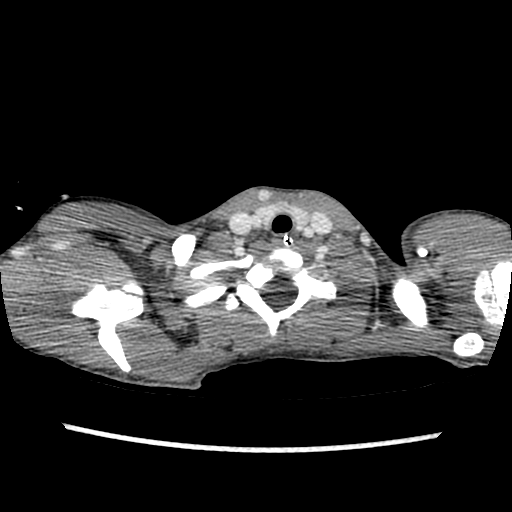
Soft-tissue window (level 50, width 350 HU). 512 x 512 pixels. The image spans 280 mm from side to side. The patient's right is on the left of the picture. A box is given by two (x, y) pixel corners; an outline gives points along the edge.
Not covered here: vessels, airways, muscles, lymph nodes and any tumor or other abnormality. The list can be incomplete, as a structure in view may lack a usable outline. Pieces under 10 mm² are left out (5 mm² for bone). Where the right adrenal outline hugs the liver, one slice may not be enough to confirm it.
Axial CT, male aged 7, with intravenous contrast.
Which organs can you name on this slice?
Spinal canal and esophagus.
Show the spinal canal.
At (264, 279)-(296, 306).
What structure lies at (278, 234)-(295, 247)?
Esophagus.
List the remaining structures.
Skeleton: outline (96, 285) (103, 285) (108, 291) (119, 290) (141, 299) (143, 308) (141, 312) (132, 318) (118, 322) (114, 326) (114, 331) (130, 367) (127, 371) (123, 370) (99, 343) (98, 333) (101, 322) (98, 319) (88, 316) (81, 317) (72, 312) (75, 304) (84, 298); (123, 283)-(142, 294); (172, 235)-(194, 265); outline (212, 284) (224, 286) (225, 289) (223, 293) (211, 301) (205, 301) (201, 305) (192, 306) (189, 304) (188, 299) (191, 296) (205, 289) (205, 285); outline (248, 255) (250, 255) (253, 258) (248, 267) (227, 265) (223, 268) (214, 270) (206, 275) (203, 279) (192, 278) (189, 276) (194, 268) (202, 264) (212, 261) (236, 262); (226, 294)-(237, 310); outline (257, 263) (265, 268) (269, 268) (272, 276) (262, 285) (254, 289) (262, 301) (275, 314) (292, 305) (298, 296) (299, 290) (294, 279) (294, 276) (298, 272) (294, 270) (300, 271) (307, 268) (306, 271) (310, 277) (321, 282) (330, 281) (335, 288) (335, 297) (319, 297) (312, 294) (289, 316) (281, 318) (275, 332) (272, 334) (267, 322) (256, 311) (244, 303) (237, 292) (239, 283) (249, 283) (246, 274); (270, 249)-(302, 269); (394, 279)-(425, 325); (454, 333)-(483, 355); (474, 261)-(510, 323)
Outer skin contour: outline (260, 186) (316, 190) (331, 196) (390, 252) (398, 248) (405, 229) (413, 221) (432, 212) (477, 210) (509, 223) (510, 303) (489, 357) (474, 367) (458, 367) (432, 357) (382, 357) (342, 362) (274, 359) (222, 369) (191, 389) (170, 389) (131, 385) (100, 377) (32, 353) (15, 338) (1, 301) (1, 250) (17, 240) (54, 203) (73, 196) (101, 196) (133, 204) (166, 220) (181, 222) (207, 212) (239, 192)